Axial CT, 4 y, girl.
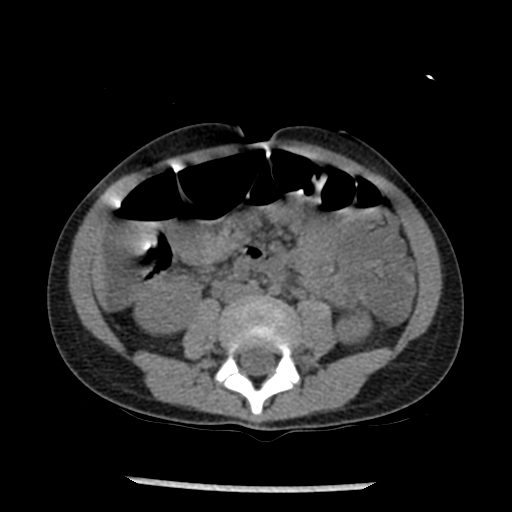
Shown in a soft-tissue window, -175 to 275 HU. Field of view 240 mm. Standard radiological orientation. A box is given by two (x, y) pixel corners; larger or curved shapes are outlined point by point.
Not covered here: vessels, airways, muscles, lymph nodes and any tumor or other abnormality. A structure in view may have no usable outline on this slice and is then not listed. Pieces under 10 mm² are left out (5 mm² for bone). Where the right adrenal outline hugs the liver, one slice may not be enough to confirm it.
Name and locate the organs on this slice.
Liver: outline (98, 244) (100, 245) (103, 254) (106, 276) (106, 287) (103, 299) (98, 295) (96, 291) (92, 277) (91, 267) (92, 255) (94, 249). Small intestine: outline (275, 146) (355, 170) (384, 191) (399, 219) (400, 232) (416, 276) (415, 301) (403, 322) (393, 324) (373, 313) (359, 299) (342, 271) (328, 261) (318, 262) (304, 273) (294, 271) (279, 286) (270, 285) (260, 273) (239, 275) (230, 259) (201, 267) (180, 262) (170, 236) (169, 223) (214, 225) (226, 221) (250, 197). Large intestine at outline (252, 149) (267, 150) (267, 157) (244, 201) (223, 218) (214, 222) (173, 219) (133, 222) (164, 226) (173, 248) (175, 267) (147, 286) (126, 306) (110, 311) (108, 268) (101, 237) (104, 224) (112, 217) (110, 209) (139, 183) (161, 170); outline (322, 265) (329, 265) (340, 274) (356, 298) (357, 303) (355, 306) (350, 308) (340, 308) (332, 305) (293, 281) (292, 278) (295, 274) (304, 277) (313, 269). The right kidney is at outline (175, 277) (187, 277) (194, 281) (201, 291) (200, 301) (188, 325) (182, 331) (173, 335) (152, 333) (137, 323) (133, 315) (133, 308) (139, 298) (151, 287). Left kidney: outline (356, 309) (369, 312) (375, 321) (375, 328) (371, 337) (365, 343) (355, 346) (344, 345) (338, 340) (335, 333) (336, 318) (342, 312). Bones: outline (281, 344) (285, 344) (289, 350) (289, 357) (297, 373) (298, 379) (290, 388) (268, 396) (263, 401) (261, 410) (258, 413) (254, 413) (249, 400) (240, 392) (227, 387) (222, 381) (218, 380) (217, 375) (224, 364) (231, 358) (235, 363) (237, 371) (249, 381) (254, 390) (258, 391) (276, 372) (284, 355) (279, 347); (254, 328)-(269, 334). Skin surface: outline (208, 122) (232, 126) (255, 143) (294, 126) (327, 126) (344, 131) (378, 152) (425, 201) (443, 227) (457, 259) (463, 288) (463, 329) (451, 366) (424, 397) (389, 415) (323, 431) (258, 431) (232, 425) (186, 427) (121, 409) (89, 389) (70, 370) (54, 341) (46, 303) (50, 264) (62, 229) (82, 199) (133, 152) (174, 130).